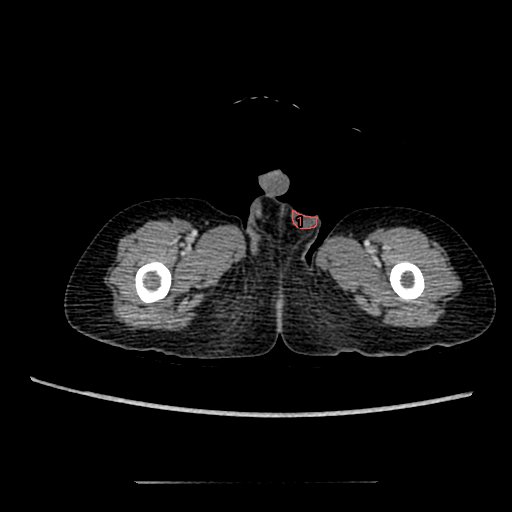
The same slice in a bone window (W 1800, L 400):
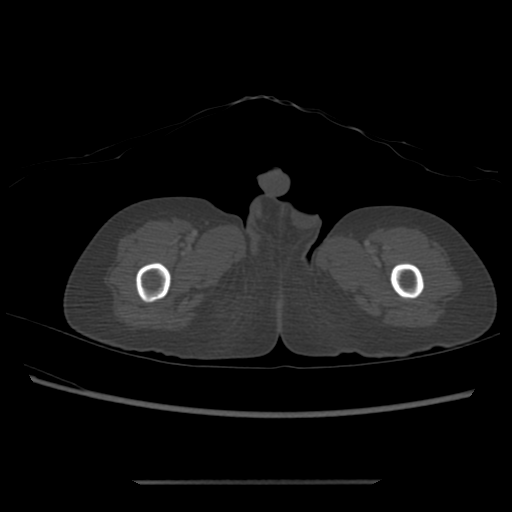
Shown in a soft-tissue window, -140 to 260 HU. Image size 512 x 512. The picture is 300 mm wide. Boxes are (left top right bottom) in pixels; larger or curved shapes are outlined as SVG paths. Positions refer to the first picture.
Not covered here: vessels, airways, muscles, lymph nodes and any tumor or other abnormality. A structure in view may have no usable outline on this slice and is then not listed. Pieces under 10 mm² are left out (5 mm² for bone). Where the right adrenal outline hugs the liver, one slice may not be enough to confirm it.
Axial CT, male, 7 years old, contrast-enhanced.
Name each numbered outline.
1: gonad (testis)
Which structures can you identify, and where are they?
- Gonad (testis): (292 210 317 228)
- Bones: (135 261 171 302); (389 262 424 299)
- Skin surface: outline M269 172L282 174L286 180L288 201L311 216L318 214L326 228L356 210L377 206L412 208L447 223L470 246L491 280L495 310L489 326L464 344L402 357H367L353 353L315 356L279 345L256 356L225 360L188 359L123 349L91 339L71 326L66 317L64 299L72 271L95 235L116 214L146 200L182 197L203 200L227 213L242 215L253 203L263 177Z